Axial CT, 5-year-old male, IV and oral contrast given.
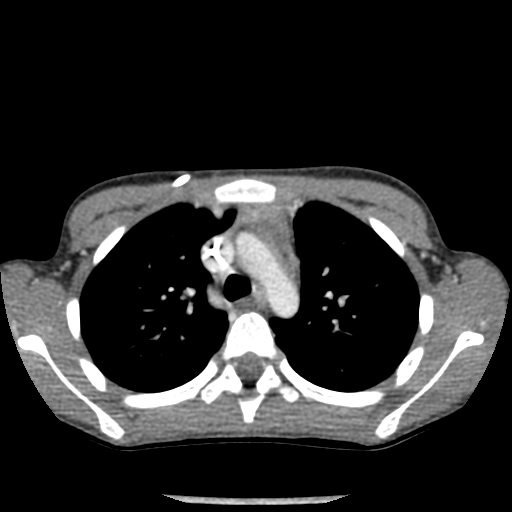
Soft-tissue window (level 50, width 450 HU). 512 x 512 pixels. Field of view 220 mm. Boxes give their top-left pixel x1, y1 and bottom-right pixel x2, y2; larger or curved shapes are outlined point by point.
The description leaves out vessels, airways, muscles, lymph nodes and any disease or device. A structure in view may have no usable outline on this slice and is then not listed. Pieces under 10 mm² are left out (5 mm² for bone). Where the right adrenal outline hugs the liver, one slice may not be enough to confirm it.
Outlined structures:
[{"structure": "right lung", "location": ["outline [176, 204, 206, 210, 217, 220, 221, 220, 228, 211, 234, 212, 231, 224, 205, 240, 199, 248, 199, 260, 210, 277, 205, 285, 207, 303, 226, 315, 227, 329, 219, 347, 195, 376, 162, 391, 136, 391, 110, 379, 95, 363, 82, 336, 80, 298, 93, 270, 133, 227] with a hole [186, 286, 196, 289, 194, 311, 190, 315, 185, 313, 186, 302, 179, 298]"]},
{"structure": "esophagus", "location": ["x1=234 y1=295 x2=265 y2=312"]},
{"structure": "thymus", "location": ["outline [245, 204, 278, 204, 284, 206, 287, 209, 287, 217, 283, 222, 280, 223, 243, 223, 238, 218, 237, 209, 239, 206]"]},
{"structure": "vertebral canal", "location": ["outline [246, 354, 255, 355, 261, 362, 262, 373, 260, 377, 256, 380, 245, 380, 242, 379, 238, 374, 238, 362]"]},
{"structure": "left lung", "location": ["outline [314, 202, 338, 208, 370, 228, 405, 264, 417, 287, 417, 325, 407, 351, 388, 376, 356, 391, 330, 389, 302, 376, 276, 343, 276, 334, 270, 325, 273, 318, 292, 318, 300, 307, 301, 261, 296, 249, 294, 219, 300, 209] with a hole [343, 293, 349, 297, 340, 308, 336, 299]"]},
{"structure": "bone", "location": ["outline [27, 335, 36, 335, 43, 341, 51, 360, 62, 375, 83, 396, 107, 414, 122, 429, 123, 433, 120, 437, 115, 438, 102, 431, 96, 413, 83, 399, 73, 392, 60, 379, 51, 365, 42, 355, 31, 350, 25, 350, 20, 347, 18, 339]", "x1=66 y1=300 x2=79 y2=337", "x1=80 y1=359 x2=104 y2=390", "x1=94 y1=227 x2=124 y2=262", "outline [210, 361, 213, 361, 215, 363, 217, 370, 192, 398, 188, 398, 170, 405, 147, 408, 131, 406, 126, 402, 127, 398, 132, 395, 165, 392, 182, 386, 199, 375]", "outline [229, 365, 233, 368, 241, 382, 240, 388, 234, 392, 229, 389, 223, 389, 212, 401, 207, 403, 201, 397, 202, 390, 217, 379, 224, 369]", "outline [242, 179, 255, 180, 273, 186, 275, 188, 273, 199, 270, 201, 218, 200, 215, 193, 215, 190, 217, 188, 225, 184, 229, 184]", "outline [251, 312, 258, 314, 266, 322, 273, 341, 275, 353, 271, 357, 268, 357, 259, 356, 252, 351, 247, 351, 239, 356, 232, 356, 226, 359, 224, 357, 224, 350, 227, 345, 228, 334, 232, 325, 241, 315]", "x1=240 y1=395 x2=263 y2=422", "x1=257 y1=366 x2=279 y2=392", "outline [283, 359, 286, 360, 288, 365, 299, 376, 316, 386, 327, 390, 344, 393, 373, 391, 379, 393, 379, 399, 372, 404, 363, 406, 343, 406, 329, 404, 312, 397, 306, 397, 280, 369, 280, 362]", "x1=281 y1=387 x2=298 y2=401", "x1=370 y1=219 x2=404 y2=254", "outline [468, 330, 481, 334, 483, 337, 483, 341, 478, 345, 467, 346, 456, 354, 441, 375, 431, 386, 413, 400, 402, 412, 394, 431, 384, 437, 380, 437, 376, 433, 376, 430, 381, 421, 401, 405, 411, 399, 429, 382, 450, 355, 460, 334]", "x1=397 y1=348 x2=423 y2=385", "x1=419 y1=296 x2=433 y2=333"]},
{"structure": "body surface (skin)", "location": ["outline [325, 165, 366, 168, 400, 180, 423, 200, 450, 244, 486, 258, 510, 283, 510, 304, 491, 355, 474, 388, 459, 407, 392, 443, 377, 447, 317, 439, 218, 438, 124, 449, 76, 429, 54, 412, 24, 364, 1, 305, 1, 264, 39, 258, 49, 253, 58, 240, 73, 202, 87, 189, 111, 178, 160, 170]"]}]